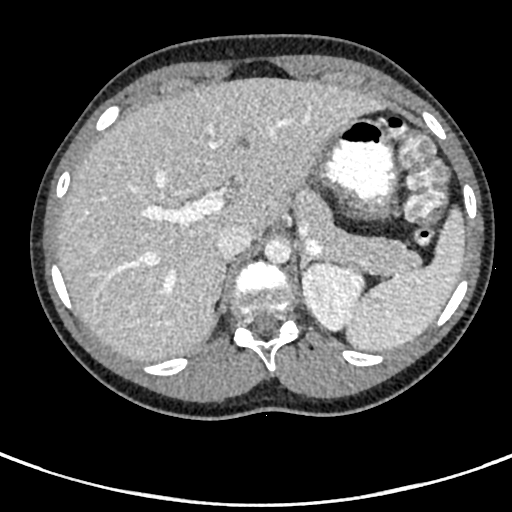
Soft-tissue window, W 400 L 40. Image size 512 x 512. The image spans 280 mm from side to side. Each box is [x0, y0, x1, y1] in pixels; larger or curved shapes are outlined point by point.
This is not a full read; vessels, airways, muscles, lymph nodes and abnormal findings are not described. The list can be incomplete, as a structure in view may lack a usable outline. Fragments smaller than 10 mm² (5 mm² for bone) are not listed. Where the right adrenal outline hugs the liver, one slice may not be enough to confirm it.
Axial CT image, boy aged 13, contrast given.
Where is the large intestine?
Outline 387,116 406,120 428,134 436,144 440,157 450,167 446,208 433,237 423,247 412,240 415,224 408,222 404,216 404,204 408,196 407,175 383,123.
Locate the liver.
Outline 253,77 350,89 371,96 385,107 356,115 336,127 319,148 274,221 248,247 224,263 209,329 194,349 158,361 141,361 121,355 95,335 81,318 60,267 60,225 76,167 105,132 134,110 195,88.
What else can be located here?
Spinal canal: outline 262,311 270,311 277,319 277,331 270,337 260,337 256,335 251,328 252,318 255,314
Spleen: outline 452,204 462,212 465,250 455,287 440,311 422,333 409,341 373,352 351,347 346,340 346,328 364,294 376,284 417,270 432,261
Stomach: outline 359,118 369,118 380,125 389,139 396,162 398,185 395,203 392,211 378,220 360,221 344,217 339,212 338,200 333,192 311,177 314,165 332,135
Pancreas: outline 304,187 312,189 328,205 336,227 348,234 401,241 419,254 422,263 400,273 377,274 344,262 318,258 323,245 304,227 297,225 294,217 294,197
Left adrenal gland: [298, 251, 313, 270]
Left kidney: outline 316,262 333,263 350,268 360,273 365,279 365,288 353,312 347,322 337,331 321,325 308,309 302,296 302,274
Bones: outline 54,267 57,268 63,280 69,299 68,305 62,301 54,286 52,279 52,269; [56, 173, 69, 196]; [97, 107, 117, 129]; outline 177,358 184,359 186,363 185,366 176,373 170,375 157,375 150,373 146,370 149,366 153,366; outline 288,321 291,321 295,325 297,329 297,335 295,338 281,345 276,350 273,357 275,366 272,370 268,368 265,361 254,350 249,347 239,345 234,338 236,331 239,328 244,328 249,331 254,339 262,342 268,342 276,338 280,334 281,327; outline 257,262 262,262 264,264 271,265 277,268 283,274 285,278 285,283 283,285 272,288 265,287 261,289 240,291 237,287 237,279 240,273 249,265; [277, 304, 285, 309]; outline 346,350 378,356 381,359 379,362 371,365 355,365 349,362 344,357 343,353; [424, 113, 444, 138]; outline 462,282 466,284 465,293 462,299 451,315 444,322 439,323 438,321 441,314 455,290; [464, 186, 475, 216]
Skin surface: outline 272,32 335,36 372,48 408,72 449,113 471,145 491,195 495,243 487,287 471,322 453,348 414,385 374,407 331,417 269,411 213,421 159,413 133,403 103,385 74,358 50,324 38,298 30,263 30,226 36,195 44,173 68,131 102,87 129,64 145,54 187,40